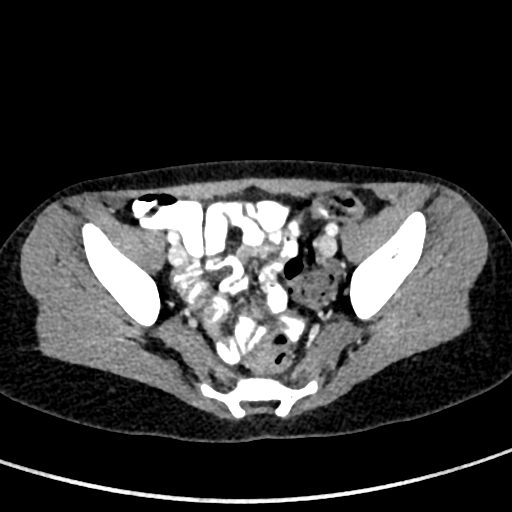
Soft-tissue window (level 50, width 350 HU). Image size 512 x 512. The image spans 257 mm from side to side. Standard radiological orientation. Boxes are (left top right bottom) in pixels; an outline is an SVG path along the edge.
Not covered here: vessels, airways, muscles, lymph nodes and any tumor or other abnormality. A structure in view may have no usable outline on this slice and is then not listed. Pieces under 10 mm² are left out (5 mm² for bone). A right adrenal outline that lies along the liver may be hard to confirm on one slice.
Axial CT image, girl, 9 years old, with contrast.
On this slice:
- Small intestine: outline M147 192H161L205 203L276 198L292 208L302 221V230L297 241L298 252L283 262L280 276L288 304L309 318L297 345L277 324L242 355L237 364L230 365L220 357L168 277L169 270L180 265L186 256L179 231L172 227H144L134 216V200Z
- Large intestine: outline M277 326H279L280 330L290 339L294 346L291 355V362L284 370L275 363L267 362L257 370L256 374L242 360V358L267 333Z; (282 254 338 311); (295 189 363 221)
- Rectum: (258 364 281 375)
- Skeleton: outline M87 223L99 228L120 253L153 280L159 297V310L152 324L143 325L137 322L94 273L86 255L82 234V229Z; outline M250 378L270 379L292 390H299L310 382L315 381L317 389L313 393L298 398L284 416H280L275 412L281 403L279 399L241 400L239 406L244 411V414L240 417H236L224 402L214 397L204 395L201 390V386L205 384L216 392L228 394L237 387L241 380Z; outline M414 212L421 213L425 221V234L419 259L374 314L368 318L359 317L350 298L353 273Z
- Outer skin contour: outline M257 158L327 160L416 170L445 178L479 201L510 232V380L463 403L411 421L332 437L243 443H195L159 437L111 435L44 417L1 397V240L35 207L58 190L87 179L191 162Z